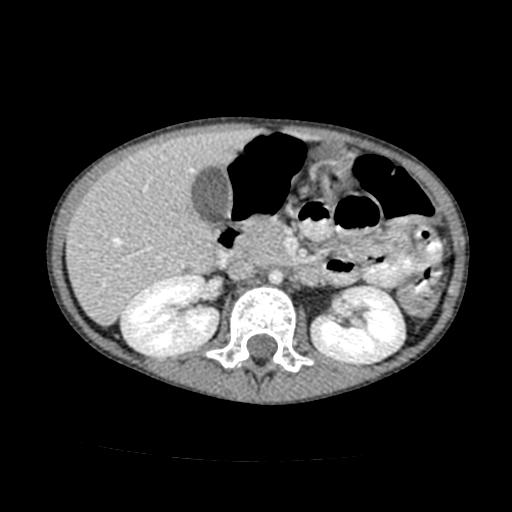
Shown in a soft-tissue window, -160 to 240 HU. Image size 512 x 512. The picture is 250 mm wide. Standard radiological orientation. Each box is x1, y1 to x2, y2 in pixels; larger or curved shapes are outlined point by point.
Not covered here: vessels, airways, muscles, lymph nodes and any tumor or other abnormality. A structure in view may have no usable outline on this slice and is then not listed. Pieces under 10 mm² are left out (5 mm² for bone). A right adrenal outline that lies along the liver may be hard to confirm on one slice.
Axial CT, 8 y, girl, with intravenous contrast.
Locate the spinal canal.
Outline [256, 334, 266, 334, 271, 336, 275, 340, 277, 346, 275, 351, 263, 357, 252, 356, 246, 347, 246, 342, 250, 337].
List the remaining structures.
Liver: outline [242, 130, 257, 133, 226, 163, 200, 168, 189, 185, 189, 202, 213, 237, 215, 254, 210, 268, 203, 272, 174, 273, 153, 281, 129, 299, 112, 323, 102, 325, 96, 322, 85, 311, 76, 294, 65, 251, 68, 225, 88, 189, 105, 171, 140, 150, 192, 135]; x1=286 y1=130 x2=321 y2=139
Right kidney: outline [180, 275, 198, 275, 205, 280, 205, 289, 200, 298, 184, 308, 214, 307, 219, 312, 218, 324, 212, 336, 195, 349, 168, 356, 149, 356, 127, 342, 122, 335, 120, 318, 141, 291, 156, 282]
Gallbladder: outline [207, 167, 216, 167, 222, 171, 229, 192, 227, 218, 224, 223, 216, 226, 211, 225, 197, 211, 190, 193, 195, 177, 201, 170]
Duodenum: outline [227, 224, 236, 224, 241, 230, 238, 242, 238, 255, 232, 258, 225, 265, 218, 267, 215, 264, 217, 255, 216, 233, 221, 227]; outline [306, 264, 314, 265, 319, 270, 319, 282, 315, 285, 306, 283, 292, 273, 290, 270, 293, 267]
Large intestine: outline [272, 130, 278, 130, 307, 144, 308, 160, 305, 170, 291, 188, 279, 215, 257, 216, 235, 222, 231, 219, 233, 192, 227, 167, 248, 143]; outline [362, 152, 387, 154, 410, 169, 421, 181, 437, 207, 438, 221, 385, 224, 378, 202, 369, 193, 351, 183, 351, 176, 345, 168, 348, 157]; outline [439, 284, 442, 287, 441, 294, 433, 311, 427, 318, 416, 317, 409, 314, 402, 307, 398, 300, 397, 292, 401, 289, 409, 287, 433, 289]
Pancreas: outline [256, 220, 271, 220, 282, 230, 284, 234, 283, 246, 291, 258, 291, 263, 289, 265, 259, 265, 251, 261, 243, 253, 241, 242, 245, 230]
Small intestine: outline [348, 191, 369, 196, 379, 209, 381, 223, 387, 228, 429, 225, 436, 229, 443, 245, 442, 274, 437, 283, 431, 286, 406, 285, 396, 289, 365, 281, 339, 287, 322, 284, 321, 246, 307, 240, 298, 231, 296, 211, 310, 198, 331, 203]
Left kidney: outline [359, 285, 373, 286, 386, 293, 397, 305, 405, 325, 402, 344, 385, 358, 368, 364, 350, 364, 327, 357, 315, 347, 310, 334, 313, 320, 321, 315, 330, 315, 343, 326, 360, 324, 364, 317, 363, 310, 358, 306, 346, 305, 338, 298, 347, 288]
Stomach: outline [325, 167, 339, 168, 347, 175, 349, 181, 345, 189, 331, 197, 325, 197, 321, 193, 317, 185, 318, 175, 320, 171]
Skeleton: outline [262, 287, 275, 288, 289, 299, 295, 314, 291, 347, 298, 355, 311, 360, 313, 362, 310, 365, 302, 363, 294, 372, 276, 363, 273, 357, 277, 351, 277, 341, 264, 332, 248, 338, 246, 342, 248, 356, 232, 367, 225, 367, 219, 360, 207, 355, 207, 352, 220, 350, 230, 342, 232, 311, 238, 300, 248, 291]
Outer skin contour: outline [220, 116, 314, 121, 350, 128, 407, 153, 444, 184, 465, 222, 469, 264, 463, 297, 455, 317, 428, 352, 396, 373, 353, 391, 301, 403, 259, 405, 203, 395, 149, 377, 106, 357, 75, 331, 54, 297, 46, 260, 50, 220, 66, 187, 93, 161, 133, 138, 180, 122]